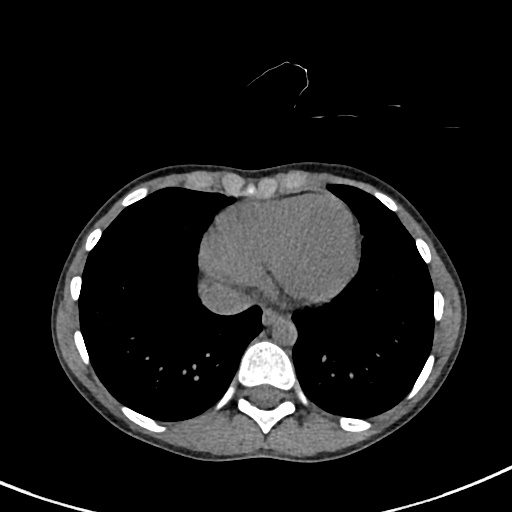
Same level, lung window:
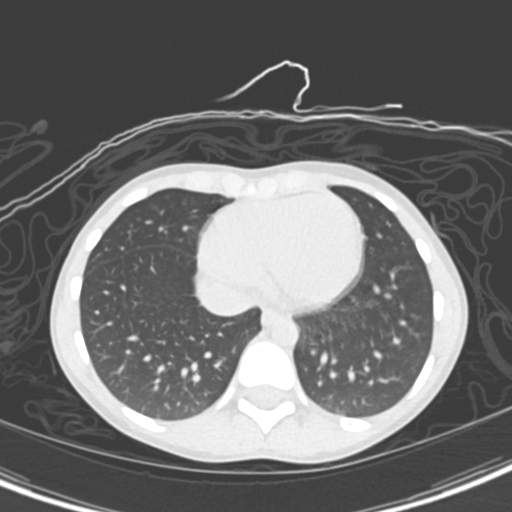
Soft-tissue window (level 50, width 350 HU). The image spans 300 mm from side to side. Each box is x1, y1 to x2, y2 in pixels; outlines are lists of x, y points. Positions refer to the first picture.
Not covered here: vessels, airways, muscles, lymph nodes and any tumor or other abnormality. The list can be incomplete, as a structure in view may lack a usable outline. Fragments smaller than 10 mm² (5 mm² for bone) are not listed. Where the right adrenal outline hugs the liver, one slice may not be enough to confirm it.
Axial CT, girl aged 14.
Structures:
| Organ or tissue | Where |
|---|---|
| Right lung | outline [165, 188, 221, 194, 232, 200, 211, 216, 199, 235, 195, 295, 204, 308, 219, 316, 235, 316, 255, 306, 261, 311, 261, 330, 245, 346, 221, 396, 196, 415, 170, 421, 149, 417, 119, 401, 109, 391, 90, 360, 80, 326, 80, 291, 88, 255, 123, 210] |
| Heart | outline [304, 187, 327, 190, 341, 200, 355, 217, 360, 253, 352, 278, 329, 300, 305, 308, 282, 308, 219, 297, 207, 286, 198, 264, 200, 243, 214, 219, 241, 200, 266, 198] |
| Spinal canal | x1=249 y1=384 x2=280 y2=409 |
| Esophagus | x1=262 y1=308 x2=281 y2=325 |
| Left lung | outline [336, 184, 356, 188, 376, 198, 397, 217, 413, 239, 433, 289, 431, 348, 419, 374, 394, 405, 366, 417, 347, 417, 327, 411, 315, 403, 300, 384, 292, 356, 299, 332, 293, 317, 325, 308, 360, 271, 365, 236, 352, 208, 330, 190] |
| Bones | x1=70 y1=277 x2=81 y2=299; x1=74 y1=331 x2=88 y2=362; x1=85 y1=229 x2=100 y2=249; x1=122 y1=189 x2=145 y2=205; outline [123, 408, 127, 408, 149, 418, 156, 425, 164, 429, 161, 431, 153, 431, 141, 426, 131, 420, 124, 413, 122, 409]; x1=218 y1=388 x2=232 y2=407; outline [241, 399, 245, 400, 251, 406, 265, 411, 274, 410, 284, 402, 290, 402, 293, 405, 294, 410, 291, 413, 288, 413, 281, 417, 271, 426, 267, 432, 264, 432, 260, 425, 250, 415, 242, 411, 238, 407, 238, 403]; x1=239 y1=342 x2=294 y2=389; x1=340 y1=418 x2=369 y2=431; x1=376 y1=193 x2=396 y2=210; outline [430, 356, 433, 357, 431, 370, 421, 387, 410, 397, 414, 385]; x1=416 y1=239 x2=430 y2=262; x1=434 y1=292 x2=444 y2=319 |
| Skin surface | outline [296, 162, 350, 166, 385, 182, 417, 210, 446, 251, 463, 288, 466, 326, 454, 363, 438, 390, 413, 417, 390, 434, 359, 451, 326, 461, 300, 462, 265, 457, 228, 461, 194, 459, 146, 443, 113, 425, 73, 385, 58, 359, 52, 340, 51, 312, 56, 286, 84, 227, 121, 188, 159, 168, 211, 164, 251, 170] |